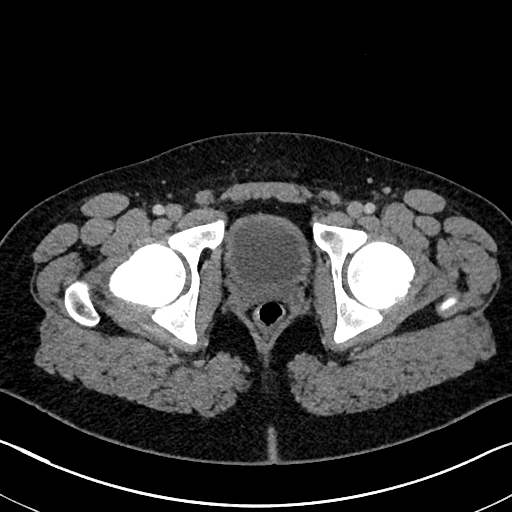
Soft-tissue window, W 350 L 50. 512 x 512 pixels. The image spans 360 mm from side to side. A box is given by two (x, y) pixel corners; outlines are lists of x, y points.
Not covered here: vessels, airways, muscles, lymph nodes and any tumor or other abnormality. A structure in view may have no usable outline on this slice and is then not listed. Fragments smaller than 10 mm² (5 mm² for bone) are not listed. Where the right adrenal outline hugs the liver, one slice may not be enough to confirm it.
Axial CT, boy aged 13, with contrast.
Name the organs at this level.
Head of the right femur, bladder, rectum and head of the left femur.
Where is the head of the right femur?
At (64, 279)-(100, 327); outline (151, 243) (171, 248) (181, 259) (186, 272) (185, 283) (180, 294) (170, 303) (158, 308) (120, 299) (109, 289) (109, 279) (113, 271) (136, 249).
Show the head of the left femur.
Outline (375, 241) (388, 242) (402, 249) (410, 257) (415, 268) (409, 292) (398, 303) (385, 310) (375, 309) (360, 302) (353, 295) (347, 282) (347, 270) (352, 256) (363, 246); (439, 296)-(458, 311).
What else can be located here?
- Bladder: outline (253, 214) (281, 216) (299, 229) (311, 255) (309, 272) (302, 282) (283, 291) (253, 295) (232, 281) (226, 264) (228, 231) (234, 221)
- Rectum: (253, 300)-(286, 342)
- Remaining bones: outline (219, 220) (223, 222) (221, 241) (214, 248) (204, 247) (199, 253) (196, 265) (199, 277) (194, 316) (196, 341) (190, 344) (178, 338) (152, 318) (159, 308) (168, 306) (185, 295) (191, 285) (191, 269) (188, 261) (180, 251) (169, 245) (168, 240) (174, 234) (184, 230); outline (315, 223) (358, 230) (367, 236) (360, 246) (345, 255) (341, 265) (341, 287) (349, 298) (376, 310) (382, 319) (375, 325) (342, 342) (336, 342) (334, 339) (337, 308) (332, 263) (329, 254) (314, 239) (313, 226)
- Body surface (skin): outline (240, 132) (295, 132) (351, 144) (447, 178) (479, 194) (509, 216) (511, 398) (445, 429) (366, 455) (306, 465) (232, 467) (177, 461) (118, 447) (80, 433) (1, 393) (1, 236) (32, 207) (82, 180) (189, 142)